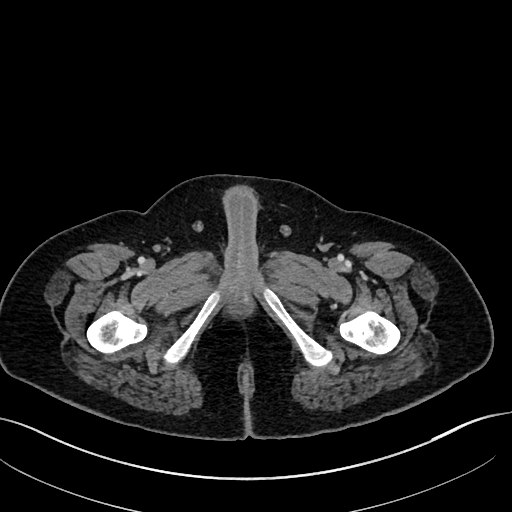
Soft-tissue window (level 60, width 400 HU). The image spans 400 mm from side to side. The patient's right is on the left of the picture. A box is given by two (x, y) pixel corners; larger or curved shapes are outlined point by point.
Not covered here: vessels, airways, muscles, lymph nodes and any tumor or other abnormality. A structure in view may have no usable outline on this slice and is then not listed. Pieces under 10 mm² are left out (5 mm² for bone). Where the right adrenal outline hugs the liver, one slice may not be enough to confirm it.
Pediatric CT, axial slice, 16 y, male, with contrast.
Structures:
Right proximal femur at (87, 311)-(146, 352). Left proximal femur at (340, 312)-(399, 353). The other bones are at outline (214, 293) (216, 294) (216, 296) (213, 297) (211, 302) (215, 302) (215, 304) (193, 337) (186, 351) (177, 361) (168, 361) (164, 356) (193, 323) (207, 299); outline (266, 290) (270, 290) (277, 297) (285, 311) (304, 333) (325, 350) (331, 353) (331, 358) (325, 364) (314, 365) (306, 358) (305, 354) (292, 333) (268, 303) (265, 296) (268, 294). Skin surface at outline (211, 174) (258, 176) (293, 182) (341, 208) (394, 220) (436, 240) (457, 259) (483, 299) (493, 328) (493, 347) (489, 358) (476, 371) (436, 397) (366, 425) (311, 437) (235, 441) (184, 439) (113, 423) (63, 403) (1, 369) (1, 292) (31, 252) (73, 226) (111, 212) (145, 210) (178, 184).